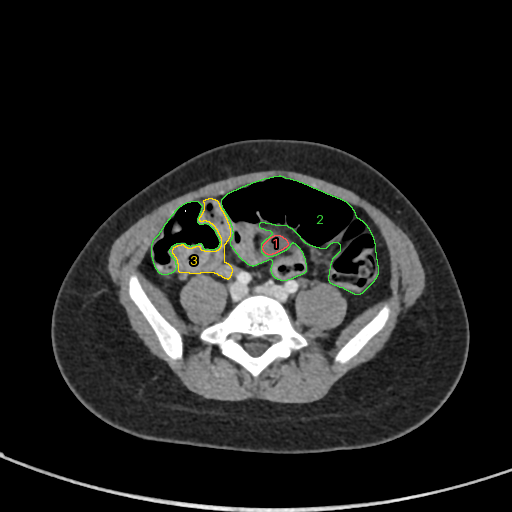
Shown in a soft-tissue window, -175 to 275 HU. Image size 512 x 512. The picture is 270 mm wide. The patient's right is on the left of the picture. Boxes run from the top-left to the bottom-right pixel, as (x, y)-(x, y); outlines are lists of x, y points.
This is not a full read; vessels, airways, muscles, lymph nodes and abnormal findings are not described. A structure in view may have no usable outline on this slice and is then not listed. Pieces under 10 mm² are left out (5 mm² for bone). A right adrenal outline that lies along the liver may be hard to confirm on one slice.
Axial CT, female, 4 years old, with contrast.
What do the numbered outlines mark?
1: urinary bladder
2: large intestine
3: small intestine
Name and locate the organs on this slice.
- Large intestine: outline (190, 201) (198, 201) (202, 205) (197, 221) (200, 224) (209, 224) (215, 230) (220, 243) (217, 248) (212, 250) (204, 249) (200, 243) (191, 246) (184, 243) (175, 244) (169, 251) (175, 260) (176, 268) (171, 273) (161, 274) (155, 268) (152, 260) (152, 241) (174, 211) (182, 204); outline (279, 175) (346, 201) (367, 225) (375, 243) (378, 274) (362, 293) (354, 294) (328, 280) (332, 258) (340, 250) (337, 242) (326, 248) (315, 247) (305, 243) (286, 225) (261, 222) (261, 228) (272, 232) (261, 244) (265, 255) (275, 255) (292, 242) (303, 253) (306, 271) (287, 280) (272, 275) (270, 259) (252, 266) (232, 248) (232, 227) (221, 199) (242, 186)
- Small intestine: outline (208, 198) (218, 201) (230, 228) (230, 236) (224, 245) (224, 261) (232, 268) (231, 275) (228, 279) (213, 272) (179, 272) (177, 260) (172, 253) (173, 247) (181, 244) (188, 248) (199, 246) (205, 251) (215, 251) (220, 247) (221, 238) (215, 227) (208, 221) (199, 220) (204, 209) (203, 200)
- Urinary bladder: outline (274, 235) (280, 235) (285, 238) (288, 242) (288, 245) (275, 253) (267, 254) (263, 251) (262, 246) (270, 237)
- Bones: outline (132, 277) (135, 277) (137, 279) (141, 289) (158, 313) (179, 334) (181, 341) (180, 357) (174, 359) (166, 353) (156, 332) (142, 311) (131, 298) (129, 293) (129, 284); outline (260, 295) (276, 300) (280, 304) (292, 328) (305, 340) (306, 344) (291, 348) (288, 356) (276, 357) (257, 375) (254, 375) (239, 362) (225, 355) (219, 343) (207, 341) (201, 335) (207, 328) (223, 322) (242, 301) with a hole (236, 331) (254, 335) (276, 333) (282, 339) (261, 356) (253, 358) (231, 339) (225, 338) (228, 333); outline (385, 307) (388, 309) (388, 315) (383, 326) (348, 360) (344, 362) (337, 360) (336, 357) (341, 349)
- Skin surface: outline (253, 139) (315, 142) (359, 158) (406, 197) (439, 242) (465, 307) (469, 332) (467, 357) (461, 376) (448, 398) (425, 422) (410, 432) (369, 449) (300, 454) (158, 443) (124, 433) (97, 417) (77, 399) (64, 380) (52, 346) (52, 313) (68, 270) (93, 233) (123, 203) (186, 160) (217, 146)